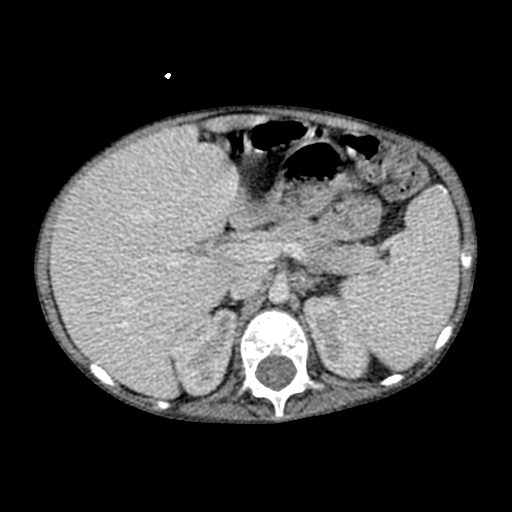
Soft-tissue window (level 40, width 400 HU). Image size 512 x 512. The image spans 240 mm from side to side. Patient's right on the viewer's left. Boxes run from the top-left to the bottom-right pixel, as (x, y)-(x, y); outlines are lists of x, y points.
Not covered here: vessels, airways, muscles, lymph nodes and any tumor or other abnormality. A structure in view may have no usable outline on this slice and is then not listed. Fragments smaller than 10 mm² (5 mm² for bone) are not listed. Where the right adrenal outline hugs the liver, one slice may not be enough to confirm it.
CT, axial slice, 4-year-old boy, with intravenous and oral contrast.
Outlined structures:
[{"structure": "spinal canal", "location": ["outline (275, 356) (284, 356) (288, 358) (295, 369) (293, 378) (281, 389) (273, 389) (265, 385) (258, 379) (256, 374) (258, 365) (264, 359)"]},
{"structure": "liver", "location": ["outline (229, 114) (268, 114) (270, 117) (249, 127) (225, 131) (201, 128) (197, 132) (197, 141) (217, 146) (233, 162) (238, 175) (237, 190) (229, 205) (223, 232) (204, 241) (201, 254) (205, 258) (220, 258) (233, 264) (264, 263) (271, 270) (270, 280) (264, 289) (243, 299) (234, 300) (227, 291) (218, 305) (180, 328) (166, 348) (180, 389) (179, 395) (170, 400) (144, 395) (91, 361) (77, 347) (65, 326) (50, 283) (50, 253) (56, 217) (75, 183) (110, 154) (171, 126) (194, 124)"], "area": "about 82.3 cm² on this slice"},
{"structure": "spleen", "location": ["outline (436, 184) (447, 190) (458, 224) (457, 296) (448, 321) (431, 345) (409, 367) (396, 371) (371, 350) (342, 299) (339, 284) (353, 274) (372, 274) (387, 266) (394, 242) (407, 233) (407, 205)"], "area": "about 28.7 cm² on this slice"},
{"structure": "stomach", "location": ["outline (314, 140) (333, 142) (348, 161) (361, 187) (340, 190) (309, 215) (289, 215) (248, 229) (232, 227) (231, 209) (264, 197) (272, 187) (286, 154) (297, 145)"], "area": "about 13.0 cm² on this slice"},
{"structure": "pancreas", "location": ["outline (304, 218) (313, 220) (327, 238) (338, 246) (354, 242) (365, 247) (376, 246) (374, 254) (383, 261) (383, 264) (374, 271) (354, 271) (348, 275) (310, 274) (305, 267) (306, 245) (301, 241) (284, 240) (275, 233) (277, 226)"], "area": "about 6.9 cm² on this slice"},
{"structure": "small intestine", "location": ["outline (356, 192) (372, 193) (379, 198) (381, 211) (377, 231) (375, 234) (365, 237) (334, 239) (321, 227) (318, 218) (328, 206)"], "area": "about 5.2 cm² on this slice"},
{"structure": "large intestine", "location": ["outline (277, 117) (304, 118) (314, 126) (326, 128) (329, 134) (325, 138) (302, 139) (273, 155) (254, 154) (239, 159) (232, 157) (222, 143) (222, 134) (234, 130) (249, 130) (260, 123)", "outline (343, 131) (372, 133) (415, 152) (417, 157) (427, 165) (426, 183) (417, 192) (402, 200) (386, 201) (380, 190) (356, 171) (353, 160) (344, 151) (339, 141)"], "area": "about 14.5 cm² on this slice"},
{"structure": "right kidney", "location": ["outline (223, 307) (234, 311) (237, 316) (235, 336) (225, 374) (219, 385) (210, 393) (191, 396) (176, 377) (168, 347) (175, 335) (188, 323)"], "area": "about 9.5 cm² on this slice"},
{"structure": "left kidney", "location": ["outline (323, 294) (337, 296) (341, 300) (349, 319) (367, 347) (368, 362) (362, 377) (341, 377) (320, 361) (306, 321) (303, 304) (307, 299)"], "area": "about 8.0 cm² on this slice"},
{"structure": "skeleton", "location": ["(91, 364)-(112, 384)", "(160, 402)-(165, 407)", "outline (271, 311) (286, 314) (301, 328) (307, 344) (305, 371) (309, 379) (320, 386) (313, 387) (308, 384) (302, 391) (290, 394) (283, 403) (280, 416) (276, 415) (276, 408) (269, 398) (253, 395) (249, 388) (239, 394) (246, 378) (242, 373) (244, 369) (242, 338) (257, 316) with a hole (271, 352) (289, 357) (297, 369) (291, 383) (280, 391) (265, 387) (254, 375) (257, 363)", "(383, 375)-(401, 384)", "(436, 326)-(450, 347)", "(462, 256)-(469, 265)"]},
{"structure": "outer skin contour", "location": ["outline (230, 105) (308, 108) (344, 114) (413, 136) (436, 149) (453, 166) (473, 214) (477, 240) (475, 276) (469, 305) (454, 340) (438, 364) (424, 377) (387, 397) (323, 415) (272, 424) (203, 423) (162, 417) (124, 403) (89, 379) (60, 347) (42, 312) (34, 277) (38, 232) (58, 190) (85, 161) (135, 128) (181, 112)"]}]